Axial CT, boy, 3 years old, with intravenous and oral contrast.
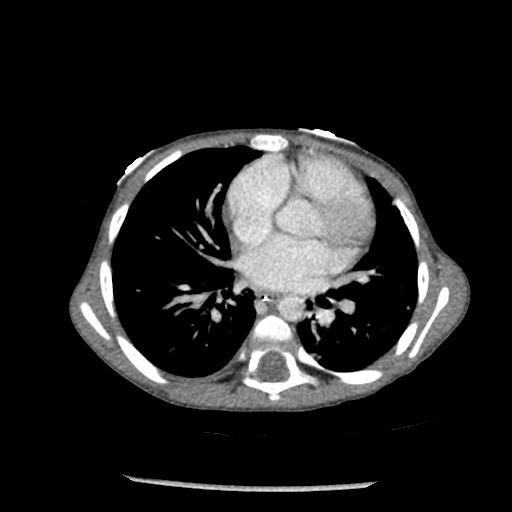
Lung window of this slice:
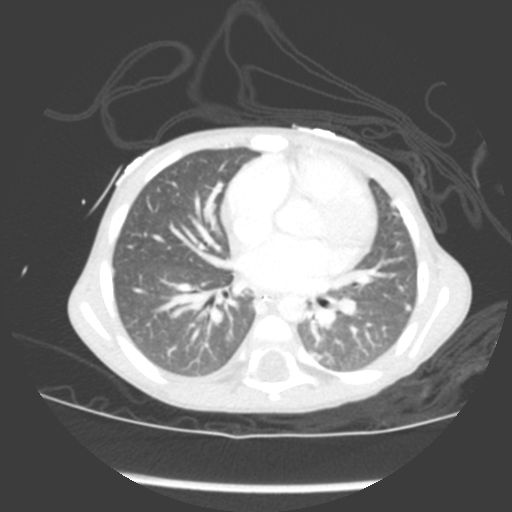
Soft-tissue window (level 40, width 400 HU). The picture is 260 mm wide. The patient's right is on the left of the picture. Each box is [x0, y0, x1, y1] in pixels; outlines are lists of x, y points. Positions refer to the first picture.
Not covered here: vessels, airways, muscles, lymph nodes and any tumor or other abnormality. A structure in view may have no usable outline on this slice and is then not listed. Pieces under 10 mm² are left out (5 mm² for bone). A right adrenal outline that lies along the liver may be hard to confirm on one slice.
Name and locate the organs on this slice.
Right lung: outline 236,144 244,144 261,154 246,164 227,188 222,218 231,257 226,260 209,259 234,271 234,293 246,289 253,292 255,320 241,346 223,368 204,377 175,376 150,362 122,328 114,305 111,249 132,200 147,181 188,152 with a hole 202,292 208,295 198,308 176,299 184,293 with a hole 213,308 221,314 217,322 211,318
Heart: outline 292,151 324,154 352,167 367,186 374,213 373,235 359,260 339,277 302,292 265,289 241,274 230,254 223,213 226,192 240,170 267,154
Esophagus: [258, 291, 277, 305]
Vertebral canal: [259, 350, 286, 381]
Left lung: outline 367,178 375,179 388,193 391,204 399,211 409,232 417,257 417,299 407,325 387,351 361,369 333,371 319,363 321,357 318,354 305,349 296,326 308,320 318,342 321,338 318,328 328,328 339,310 352,314 356,303 346,297 335,299 327,296 330,305 321,307 316,298 352,282 363,285 372,276 380,275 374,267 355,268 370,249 376,230 376,207
Bone: outline 84,303 89,307 101,327 108,335 108,337 106,338 101,335 85,317 81,308 82,304; outline 104,263 108,267 110,272 110,303 113,312 112,314 106,307 100,284 100,270 102,264; [109, 206, 127, 239]; outline 120,338 130,344 153,367 155,373 163,380 163,382 155,381 149,378 132,363 119,343; outline 175,152 179,152 179,156 177,158 166,164 151,177 147,179 146,178 146,175 156,165; outline 285,352 289,353 292,356 300,374 312,378 313,382 307,381 283,389 276,394 278,396 277,399 271,399 271,394 267,391 249,386 245,383 245,380 247,378 250,380 254,380 260,384 265,382 286,382 290,378 291,373 287,366 287,359 284,355; [249, 351, 263, 370]; [252, 135, 287, 150]; [255, 316, 290, 339]; [298, 348, 317, 365]; [338, 370, 379, 384]; outline 398,201 400,201 403,204 412,216 416,224 418,232 417,243 414,240 402,213 396,204; [397, 324, 416, 353]; outline 444,287 448,290 447,301 431,322 416,353 413,356 410,356 410,353 436,308 439,294 442,288; [418, 264, 428, 301]
Body surface (skin): outline 246,128 322,130 345,138 386,162 404,179 433,237 465,275 469,299 456,328 414,369 370,395 299,412 235,412 183,407 164,401 125,379 87,345 74,326 70,314 72,294 118,183 128,167 150,151 189,136